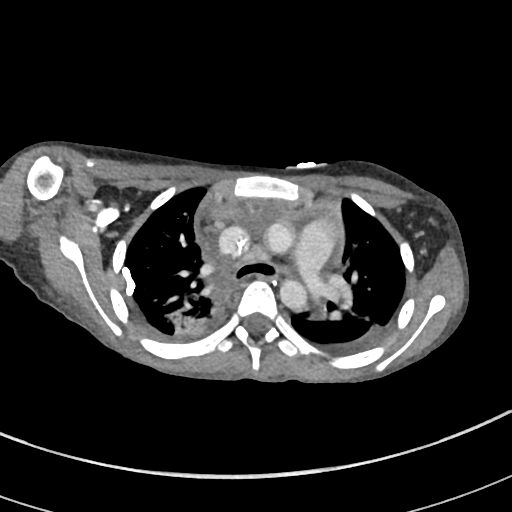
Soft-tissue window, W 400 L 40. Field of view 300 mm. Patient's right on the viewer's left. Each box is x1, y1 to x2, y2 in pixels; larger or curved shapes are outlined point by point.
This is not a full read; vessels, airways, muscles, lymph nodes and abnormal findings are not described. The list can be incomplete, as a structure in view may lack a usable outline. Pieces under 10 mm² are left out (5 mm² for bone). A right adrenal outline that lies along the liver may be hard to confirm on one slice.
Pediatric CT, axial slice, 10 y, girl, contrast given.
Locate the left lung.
At x1=292 y1=316 x2=369 y2=341; outline [345, 199, 375, 219, 395, 243, 399, 252, 403, 265, 403, 289, 395, 308, 384, 323, 354, 310, 354, 293, 360, 274, 352, 265, 351, 258, 359, 243, 347, 243, 346, 222, 342, 212].
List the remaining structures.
- Spinal canal: x1=244 y1=313 x2=270 y2=335
- Right lung: outline [194, 188, 203, 191, 191, 216, 191, 241, 199, 249, 199, 260, 194, 270, 184, 268, 171, 274, 186, 278, 189, 283, 180, 293, 173, 293, 161, 304, 166, 309, 162, 316, 168, 325, 167, 330, 162, 330, 148, 320, 134, 296, 136, 283, 126, 263, 126, 256, 131, 242, 148, 219, 174, 197] with a hole [181, 231, 189, 244, 186, 248, 177, 240]
- Esophagus: x1=259 y1=275 x2=281 y2=286
- Bones: x1=27 y1=156 x2=63 y2=200; outline [62, 237, 73, 242, 79, 248, 82, 256, 85, 277, 89, 288, 102, 311, 108, 319, 115, 324, 121, 331, 119, 335, 113, 331, 97, 309, 90, 297, 83, 281, 82, 275, 76, 264, 67, 257, 60, 249, 60, 239]; outline [113, 289, 118, 292, 122, 297, 126, 306, 127, 317, 125, 322, 122, 321, 116, 315, 113, 309, 110, 296, 110, 292]; x1=113 y1=241 x2=125 y2=272; outline [234, 315, 237, 316, 237, 323, 219, 342, 220, 344, 224, 342, 231, 343, 230, 347, 225, 351, 221, 350, 216, 345, 212, 350, 200, 355, 184, 356, 180, 358, 163, 358, 146, 349, 141, 342, 143, 339, 153, 340, 160, 343, 178, 344, 199, 341, 226, 325]; x1=151 y1=188 x2=174 y2=208; x1=235 y1=176 x2=297 y2=199; x1=235 y1=326 x2=247 y2=343; x1=238 y1=282 x2=276 y2=318; x1=249 y1=347 x2=260 y2=369; x1=265 y1=328 x2=278 y2=341; outline [279, 316, 304, 341, 317, 350, 317, 352, 310, 351, 307, 353, 303, 353, 293, 343, 292, 345, 296, 349, 295, 353, 292, 355, 288, 355, 285, 353, 278, 344, 282, 341, 285, 340, 289, 342, 290, 340, 277, 325, 276, 320]; outline [374, 348, 382, 348, 383, 351, 377, 359, 366, 365, 353, 368, 341, 368, 333, 365, 332, 363, 339, 358, 350, 356]; x1=352 y1=194 x2=374 y2=214; outline [436, 295, 441, 295, 444, 298, 445, 303, 443, 307, 428, 319, 419, 333, 402, 352, 382, 369, 378, 369, 377, 366, 379, 364, 398, 351, 412, 337, 424, 320, 428, 312, 431, 299]; x1=398 y1=299 x2=414 y2=328; x1=400 y1=243 x2=413 y2=270
- Skin surface: outline [44, 141, 77, 142, 218, 164, 283, 167, 300, 171, 317, 168, 325, 162, 345, 160, 383, 166, 432, 193, 452, 214, 461, 235, 469, 279, 465, 313, 454, 331, 427, 355, 397, 371, 366, 381, 309, 383, 200, 379, 165, 373, 132, 361, 39, 299, 1, 262, 1, 162, 25, 147]